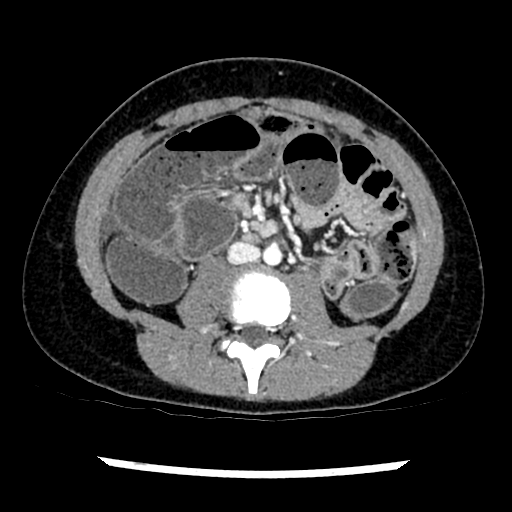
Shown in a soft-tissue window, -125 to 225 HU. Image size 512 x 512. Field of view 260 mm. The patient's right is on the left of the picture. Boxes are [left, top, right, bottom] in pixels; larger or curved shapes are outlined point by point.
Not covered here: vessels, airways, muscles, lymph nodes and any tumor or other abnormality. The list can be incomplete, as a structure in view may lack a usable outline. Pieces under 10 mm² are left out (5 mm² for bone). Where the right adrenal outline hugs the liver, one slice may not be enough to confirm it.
CT, axial slice, female aged 10, IV contrast given.
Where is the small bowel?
Outline 224,114 243,118 266,137 285,138 314,132 336,142 359,142 369,148 394,176 394,184 400,189 398,198 405,204 405,217 415,233 417,251 411,278 397,284 376,276 362,280 352,275 345,280 338,298 329,299 320,281 317,257 335,254 351,239 366,244 370,232 354,228 343,212 334,215 326,225 305,229 302,217 292,203 294,188 284,169 270,179 213,189 217,200 239,192 247,192 249,197 239,211 239,226 234,238 224,249 208,257 185,260 155,241 121,229 114,218 111,201 124,174 164,141.
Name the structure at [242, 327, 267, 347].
Vertebral canal.
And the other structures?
Large bowel: outline 121,234 150,242 174,255 187,272 188,281 184,293 167,303 147,304 131,298 120,290 108,270 105,250 108,244; outline 256,107 276,110 311,120 322,124 326,128 322,132 307,130 291,135 268,135 239,113 243,110; [340, 280, 397, 319]
Bone: outline 226,340 228,340 230,343 233,341 242,342 253,350 266,343 274,344 279,348 280,354 277,358 269,357 265,361 259,373 257,391 255,393 250,393 248,391 248,380 241,360 238,357 230,357 227,353 227,348 222,347 223,342; [233, 272, 290, 326]
Body surface (skin): outline 229,57 299,60 351,78 399,113 429,145 451,176 477,240 484,300 479,329 469,351 438,382 368,407 241,415 142,401 113,393 60,366 34,339 22,303 24,262 40,212 69,161 95,129 146,84 183,66